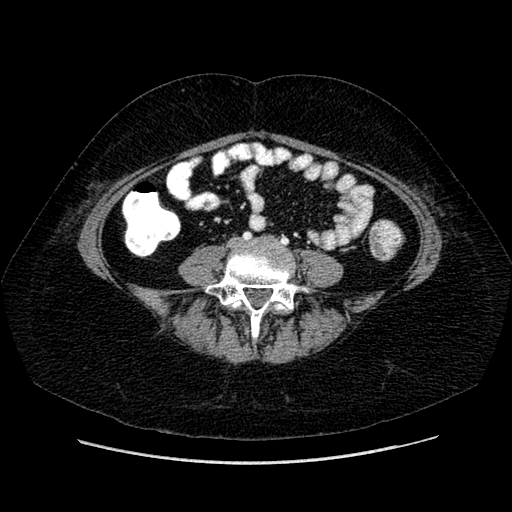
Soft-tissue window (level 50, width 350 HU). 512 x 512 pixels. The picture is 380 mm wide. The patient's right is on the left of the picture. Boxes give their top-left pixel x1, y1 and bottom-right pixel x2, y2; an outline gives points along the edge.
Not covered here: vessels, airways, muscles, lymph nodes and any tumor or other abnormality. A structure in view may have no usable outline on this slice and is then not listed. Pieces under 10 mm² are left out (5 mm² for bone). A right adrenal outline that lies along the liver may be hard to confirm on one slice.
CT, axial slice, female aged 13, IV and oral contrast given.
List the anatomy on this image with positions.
[{"structure": "large intestine", "location": ["outline [143, 179, 150, 180, 156, 185, 161, 205, 174, 212, 180, 220, 178, 233, 171, 239, 160, 241, 154, 250, 146, 256, 137, 255, 127, 247, 124, 237, 127, 223, 122, 212, 124, 197, 135, 183]", "x1=369 y1=220 x2=404 y2=260"]},
{"structure": "small intestine", "location": ["outline [196, 155, 199, 155, 201, 160, 189, 175, 189, 189, 196, 194, 211, 192, 222, 198, 226, 202, 226, 205, 221, 205, 211, 211, 193, 210, 189, 208, 181, 199, 176, 198, 170, 193, 166, 185, 166, 176, 170, 168, 174, 164]", "outline [247, 141, 257, 141, 268, 148, 282, 146, 294, 155, 307, 152, 319, 164, 333, 160, 339, 165, 339, 175, 351, 174, 357, 184, 372, 186, 373, 208, 363, 231, 351, 243, 330, 251, 313, 243, 307, 229, 310, 227, 319, 232, 329, 227, 341, 217, 341, 209, 328, 187, 307, 181, 302, 172, 288, 169, 283, 163, 265, 165, 256, 176, 255, 184, 263, 190, 261, 214, 269, 224, 261, 231, 253, 231, 248, 225, 250, 203, 236, 177, 242, 170, 228, 170, 219, 176, 211, 170, 211, 159, 216, 153]"]},
{"structure": "bones", "location": ["outline [236, 255, 247, 255, 259, 260, 265, 259, 265, 264, 274, 271, 287, 272, 288, 276, 285, 282, 296, 288, 292, 295, 291, 308, 286, 305, 278, 308, 276, 302, 270, 300, 273, 293, 273, 289, 270, 287, 242, 288, 249, 305, 254, 310, 259, 310, 267, 304, 259, 319, 258, 333, 255, 337, 252, 334, 251, 326, 252, 311, 241, 299, 239, 300, 240, 303, 234, 307, 230, 303, 222, 303, 219, 296, 206, 291, 208, 286, 214, 287, 222, 281, 226, 274, 228, 262]"]},
{"structure": "skin surface", "location": ["outline [207, 73, 229, 74, 248, 80, 289, 74, 343, 80, 389, 102, 428, 139, 483, 213, 511, 258, 510, 292, 499, 332, 481, 375, 469, 390, 409, 417, 361, 431, 307, 439, 244, 442, 193, 439, 129, 427, 61, 399, 34, 381, 18, 349, 2, 297, 1, 275, 6, 266, 65, 173, 118, 111, 157, 86]"]}]